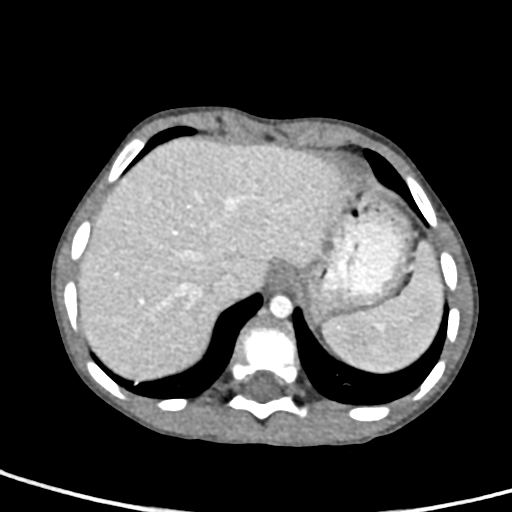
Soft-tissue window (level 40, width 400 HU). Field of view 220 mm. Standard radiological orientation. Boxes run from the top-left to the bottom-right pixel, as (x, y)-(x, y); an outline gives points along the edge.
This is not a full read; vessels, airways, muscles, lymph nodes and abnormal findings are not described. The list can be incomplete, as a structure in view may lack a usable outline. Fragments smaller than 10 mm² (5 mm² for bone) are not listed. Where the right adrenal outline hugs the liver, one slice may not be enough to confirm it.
CT, axial slice, boy, 5 years old, contrast given.
On this slice:
| Organ or tissue | Where |
|---|---|
| Liver | outline (184, 138) (200, 138) (228, 148) (268, 145) (301, 152) (333, 165) (341, 176) (341, 187) (328, 217) (321, 251) (311, 264) (302, 268) (272, 257) (263, 283) (244, 297) (234, 274) (219, 276) (211, 289) (220, 311) (211, 326) (201, 357) (192, 365) (168, 375) (133, 379) (107, 366) (86, 339) (79, 309) (80, 267) (96, 220) (117, 184) (157, 147); 75.4 cm² |
| Right lung | outline (257, 294) (261, 297) (261, 304) (238, 329) (225, 366) (204, 389) (186, 397) (156, 397) (137, 393) (117, 379) (117, 377) (135, 387) (139, 384) (165, 380) (191, 370) (208, 353) (218, 319) (229, 308); outline (171, 128) (188, 128) (192, 130) (192, 132) (184, 135) (176, 135) (174, 137) (170, 137) (164, 141) (156, 143) (150, 149) (144, 152) (147, 144) (157, 134) (165, 130) (169, 130); 7.0 cm² |
| Spinal canal | (249, 372)-(279, 402) |
| Esophagus | (268, 270)-(293, 291) |
| Left lung | outline (296, 309) (300, 310) (307, 327) (330, 356) (371, 374) (391, 374) (413, 364) (430, 347) (444, 318) (445, 337) (435, 364) (408, 393) (384, 403) (343, 403) (320, 393) (304, 370) (294, 329) (293, 316); outline (369, 150) (377, 153) (384, 158) (396, 171) (409, 190) (416, 210) (412, 208) (398, 193) (384, 185) (377, 178) (365, 155) (365, 153); 11.5 cm² |
| Stomach | outline (357, 176) (365, 179) (410, 220) (414, 232) (411, 259) (399, 289) (391, 297) (336, 311) (314, 323) (305, 297) (302, 273) (312, 267) (322, 254) (334, 206) (347, 184); 18.9 cm² |
| Spleen | outline (422, 239) (427, 239) (433, 246) (442, 292) (441, 316) (430, 343) (413, 361) (392, 371) (372, 371) (349, 363) (328, 345) (322, 325) (334, 316) (368, 310) (396, 297) (412, 277) (417, 247); 14.7 cm² |
| Bones | (64, 282)-(76, 328); (71, 222)-(89, 259); outline (89, 362) (96, 365) (114, 382) (123, 396) (122, 398) (114, 395) (94, 379) (88, 369) (87, 365); outline (134, 140) (139, 140) (142, 142) (142, 147) (119, 175) (115, 179) (110, 181) (109, 175) (115, 161) (126, 146); (159, 399)-(185, 410); outline (236, 396) (241, 396) (247, 400) (251, 400) (259, 404) (265, 404) (273, 400) (288, 397) (298, 410) (304, 409) (305, 414) (302, 416) (292, 411) (277, 409) (265, 417) (260, 418) (247, 409) (232, 407) (229, 404); (233, 329)-(296, 382); (350, 407)-(388, 420); outline (409, 177) (417, 183) (429, 201) (435, 215) (435, 225) (432, 225) (427, 220) (416, 203) (408, 184) (407, 179); outline (439, 362) (443, 362) (444, 364) (444, 369) (441, 376) (421, 397) (418, 399) (414, 399) (414, 397) (420, 391) (421, 386) (426, 378); (441, 253)-(456, 289); (447, 309)-(459, 341) |
| Skin surface | outline (204, 106) (229, 107) (273, 118) (325, 117) (360, 125) (395, 146) (446, 209) (473, 267) (478, 293) (477, 322) (469, 349) (452, 381) (431, 405) (408, 423) (369, 441) (343, 446) (275, 447) (183, 439) (159, 433) (134, 421) (93, 391) (73, 366) (60, 336) (51, 296) (54, 253) (70, 216) (104, 165) (138, 125) (163, 112) |